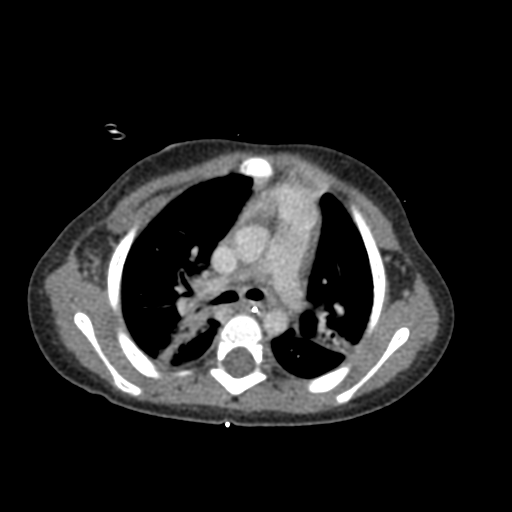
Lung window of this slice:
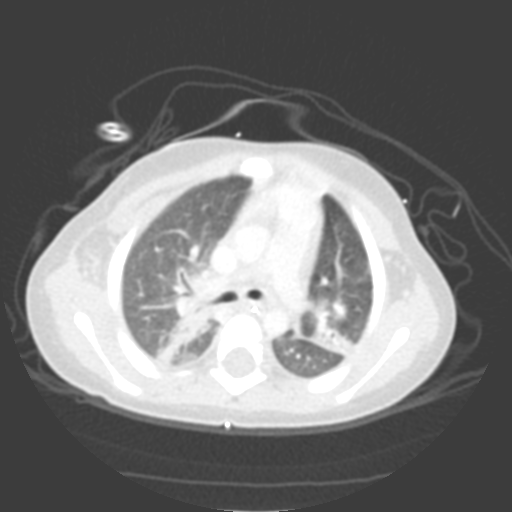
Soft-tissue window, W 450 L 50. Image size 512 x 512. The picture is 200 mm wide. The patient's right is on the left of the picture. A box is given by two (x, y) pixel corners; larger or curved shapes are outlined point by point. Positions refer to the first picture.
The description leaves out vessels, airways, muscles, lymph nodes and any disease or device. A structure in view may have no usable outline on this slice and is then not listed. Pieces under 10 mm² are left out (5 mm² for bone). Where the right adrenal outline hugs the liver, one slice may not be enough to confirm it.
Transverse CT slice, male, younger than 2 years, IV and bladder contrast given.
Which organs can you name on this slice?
Right lung, heart, spinal canal, esophagus, thymus and left lung.
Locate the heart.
Outline (283, 180) (301, 182) (319, 198) (319, 235) (299, 311) (289, 309) (261, 281) (236, 284) (218, 281) (212, 275) (210, 262) (212, 253) (232, 228) (247, 201) (256, 192).
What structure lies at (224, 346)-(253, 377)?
Spinal canal.
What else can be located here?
Right lung: outline (230, 174) (249, 179) (249, 195) (207, 259) (197, 259) (200, 248) (194, 245) (189, 250) (189, 263) (177, 269) (173, 286) (176, 294) (172, 303) (177, 318) (167, 333) (165, 345) (151, 355) (134, 339) (122, 309) (124, 265) (130, 250) (150, 223) (184, 192); (180, 329)-(213, 355)
Esophagus: (226, 302)-(267, 317)
Thymus: (254, 177)-(267, 189)
Left lung: outline (326, 194) (331, 194) (343, 205) (359, 232) (369, 262) (372, 303) (366, 326) (354, 343) (328, 326) (328, 313) (323, 308) (318, 307) (314, 311) (317, 341) (341, 354) (343, 359) (328, 371) (306, 378) (294, 375) (280, 365) (271, 342) (287, 330) (297, 330) (300, 316) (311, 307) (306, 298) (308, 278) (322, 227) (320, 200)
Bones: outline (78, 312) (85, 314) (89, 318) (96, 341) (107, 361) (125, 380) (133, 384) (140, 390) (138, 394) (136, 395) (128, 391) (124, 391) (116, 385) (114, 378) (104, 361) (88, 338) (76, 325) (74, 321) (74, 316); outline (132, 230) (134, 231) (134, 234) (129, 245) (129, 248) (127, 250) (127, 253) (125, 255) (125, 259) (123, 261) (119, 279) (117, 303) (114, 308) (110, 303) (108, 297) (109, 265) (116, 248); outline (120, 333) (124, 334) (147, 358) (157, 372) (157, 377) (147, 376) (143, 374) (131, 363) (123, 352) (120, 345); outline (220, 367) (233, 378) (242, 378) (253, 373) (256, 370) (263, 374) (265, 378) (240, 393) (233, 394) (229, 392) (210, 373) (211, 370); (217, 315)-(262, 363); (242, 158)-(271, 177); (309, 367)-(348, 392); outline (402, 327) (407, 328) (409, 331) (407, 339) (393, 351) (373, 374) (359, 386) (347, 400) (339, 402) (336, 399) (336, 397) (356, 385) (369, 372) (380, 360) (387, 349) (393, 335); outline (354, 211) (356, 211) (361, 216) (369, 229) (371, 236) (375, 242) (375, 246) (379, 254) (379, 257) (381, 259) (385, 278) (384, 296) (380, 313) (375, 325) (372, 328) (370, 328) (370, 322) (375, 297) (374, 277) (372, 274) (372, 267) (368, 251) (356, 221)
Skin surface: outline (202, 139) (326, 146) (361, 161) (389, 185) (416, 238) (443, 279) (452, 304) (452, 327) (446, 347) (420, 383) (397, 400) (358, 417) (297, 426) (240, 426) (180, 420) (132, 410) (74, 384) (49, 363) (37, 343) (29, 317) (29, 286) (43, 254) (55, 238) (132, 165) (170, 145)